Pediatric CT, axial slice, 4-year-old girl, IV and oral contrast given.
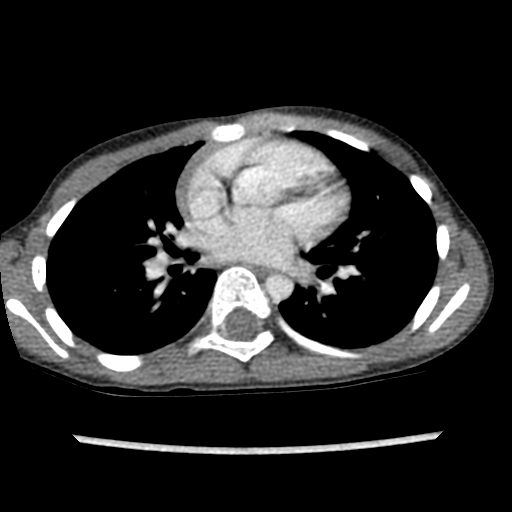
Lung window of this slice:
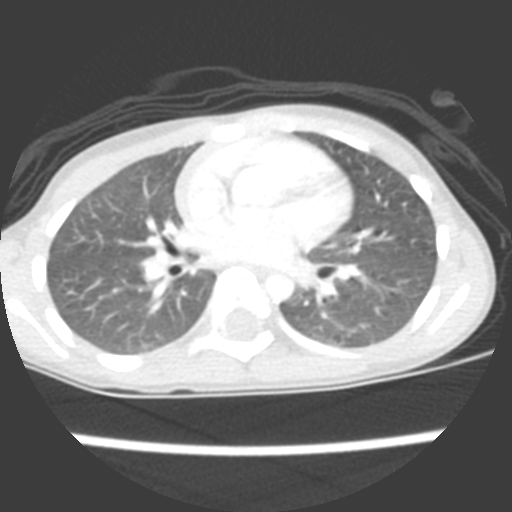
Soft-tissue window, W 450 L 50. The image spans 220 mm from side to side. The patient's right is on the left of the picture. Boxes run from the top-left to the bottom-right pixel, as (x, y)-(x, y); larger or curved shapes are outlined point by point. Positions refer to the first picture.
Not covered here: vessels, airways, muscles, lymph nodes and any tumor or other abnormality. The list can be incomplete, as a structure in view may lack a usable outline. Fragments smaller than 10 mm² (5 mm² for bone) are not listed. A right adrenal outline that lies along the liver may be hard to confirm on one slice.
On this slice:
Spinal canal at (224, 307)-(256, 340). Right lung at outline (178, 148) (190, 150) (173, 189) (180, 221) (175, 223) (167, 219) (158, 225) (151, 217) (147, 219) (149, 234) (145, 243) (154, 253) (140, 266) (150, 292) (152, 310) (160, 306) (166, 292) (183, 276) (203, 272) (212, 274) (214, 278) (209, 296) (194, 323) (175, 339) (135, 351) (109, 351) (75, 332) (58, 311) (47, 279) (50, 247) (74, 208) (96, 188) (131, 164). Left lung: outline (310, 134) (337, 140) (384, 161) (405, 177) (427, 206) (433, 220) (437, 257) (427, 292) (403, 326) (388, 337) (367, 345) (345, 346) (308, 336) (294, 328) (280, 310) (283, 302) (304, 290) (313, 290) (318, 300) (333, 296) (339, 282) (361, 273) (349, 260) (357, 248) (348, 246) (337, 234) (351, 214) (351, 186) (339, 167) (309, 141) (307, 137). Heart at outline (259, 140) (295, 142) (318, 154) (343, 184) (343, 211) (321, 238) (294, 257) (273, 262) (221, 257) (204, 246) (195, 235) (186, 213) (186, 188) (195, 169) (212, 153). Thymus at outline (212, 141) (219, 142) (221, 145) (217, 149) (208, 153) (191, 171) (184, 188) (184, 208) (186, 215) (184, 218) (182, 218) (176, 201) (176, 188) (179, 177) (194, 153) (205, 143). Esophagus at (251, 264)-(268, 277). Bones at outline (12, 298) (16, 299) (24, 306) (30, 315) (54, 343) (67, 353) (66, 357) (62, 357) (58, 354) (30, 322) (20, 315) (15, 314) (8, 308) (6, 303) (9, 299); (32, 256)-(45, 290); (46, 200)-(74, 236); (46, 308)-(73, 345); (98, 354)-(140, 371); outline (232, 267) (244, 268) (253, 275) (269, 308) (266, 316) (259, 317) (243, 305) (237, 305) (225, 315) (222, 322) (214, 329) (220, 337) (226, 340) (242, 342) (252, 342) (262, 332) (269, 332) (272, 337) (271, 341) (245, 361) (212, 347) (196, 348) (193, 346) (198, 340) (214, 330) (211, 304) (216, 283) (219, 276); (214, 126)-(242, 143); outline (280, 322) (282, 322) (295, 333) (308, 340) (355, 356) (331, 355) (313, 350) (299, 343) (283, 328); (328, 130)-(367, 149); (411, 176)-(431, 202); (413, 286)-(439, 329); outline (464, 284) (467, 284) (469, 287) (465, 299) (435, 330) (431, 332) (429, 330) (429, 327) (439, 316) (456, 292); (437, 225)-(449, 258). Skin surface at outline (276, 106) (325, 107) (362, 116) (399, 136) (426, 161) (475, 226) (490, 257) (493, 290) (485, 313) (472, 331) (448, 351) (421, 365) (368, 379) (309, 389) (148, 394) (82, 383) (27, 359) (16, 343) (1, 305) (4, 301) (0, 280) (1, 231) (31, 210) (56, 175) (86, 150) (134, 130).